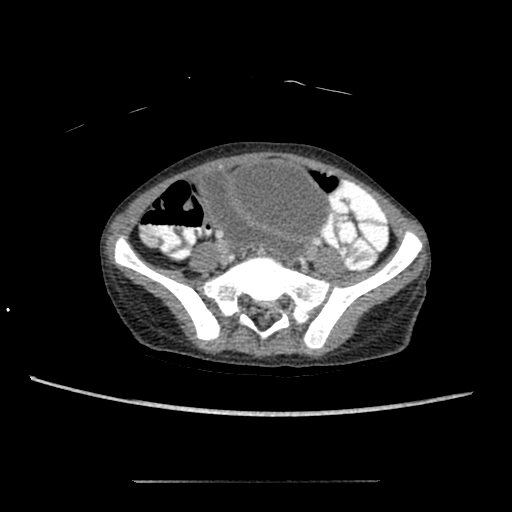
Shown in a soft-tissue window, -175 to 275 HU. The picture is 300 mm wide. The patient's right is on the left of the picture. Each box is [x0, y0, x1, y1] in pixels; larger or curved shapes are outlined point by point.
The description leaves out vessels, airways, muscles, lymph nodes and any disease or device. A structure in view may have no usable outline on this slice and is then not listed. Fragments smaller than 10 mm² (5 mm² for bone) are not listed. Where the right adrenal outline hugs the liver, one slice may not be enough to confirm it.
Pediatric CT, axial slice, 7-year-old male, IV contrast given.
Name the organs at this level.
Large intestine, urinary bladder and small intestine.
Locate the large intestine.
Outline 218,167 225,171 232,201 239,212 263,230 305,240 306,246 301,255 287,257 259,248 236,252 229,246 220,227 213,229 210,238 198,239 189,257 181,262 173,261 159,249 143,244 137,222 146,208 174,181 190,173.
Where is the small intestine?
Outline 309,168 330,172 352,182 367,192 383,211 389,226 388,242 377,260 366,269 357,271 349,268 338,251 322,236 329,201 309,174.
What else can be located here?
- Urinary bladder: outline 268,159 282,159 299,165 325,195 327,212 320,228 311,238 294,237 262,227 237,206 232,193 232,174 244,164
- Bones: outline 121,237 135,256 148,268 190,287 199,296 219,326 218,335 216,337 207,340 199,338 190,315 171,291 158,281 130,267 119,264 115,260 116,242; outline 254,258 269,258 284,268 322,280 329,285 324,298 306,312 307,318 302,322 294,317 295,301 285,292 273,300 256,300 242,292 236,297 238,310 230,315 224,314 215,299 205,293 204,286 236,265; [240, 314, 257, 331]; outline 284,313 288,318 288,325 286,327 277,329 265,337 262,337 259,332 264,332 270,328 282,317; outline 406,232 411,232 421,243 421,248 415,257 393,277 358,296 338,318 323,344 318,348 309,347 304,341 306,332 329,299 333,289 335,287 352,286 376,274 395,255
- Skin surface: outline 233,142 298,143 327,150 367,174 419,222 429,243 431,265 421,309 411,336 400,351 378,359 339,366 255,368 156,351 141,344 128,330 110,299 102,274 100,243 109,218 132,192 166,168 201,150